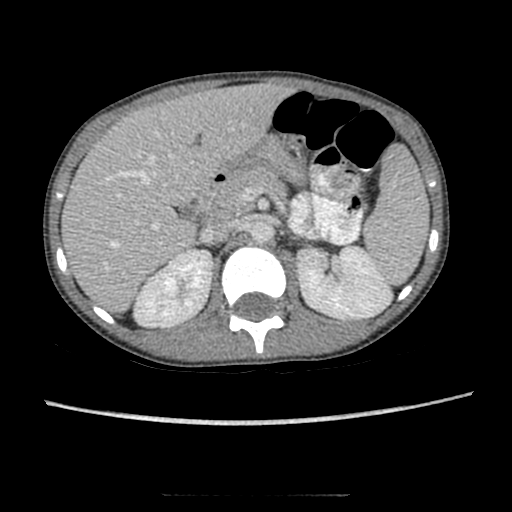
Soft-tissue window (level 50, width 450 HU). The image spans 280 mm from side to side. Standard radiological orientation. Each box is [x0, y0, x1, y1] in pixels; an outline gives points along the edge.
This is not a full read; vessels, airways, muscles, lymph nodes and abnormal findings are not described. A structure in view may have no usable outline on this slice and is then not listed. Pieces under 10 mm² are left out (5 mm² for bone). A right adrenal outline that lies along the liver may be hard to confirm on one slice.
Transverse CT slice, male aged 8, IV and oral contrast given.
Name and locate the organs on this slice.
[{"structure": "vertebral canal", "location": ["outline 249,292 261,293 267,298 269,302 269,312 264,318 260,320 243,318 239,316 235,311 235,302 241,296"]},
{"structure": "liver", "location": ["outline 266,83 291,87 295,91 277,105 263,137 217,169 201,184 191,201 171,206 180,218 196,228 195,241 152,270 139,284 124,311 110,311 97,304 72,271 61,229 68,193 90,149 113,124 136,110 214,88"]},
{"structure": "spleen", "location": ["outline 394,143 403,144 413,156 429,204 428,232 421,258 411,274 397,284 384,274 363,238 364,220 374,209 379,194 380,158 386,148"]},
{"structure": "stomach", "location": ["outline 269,142 285,147 304,163 306,167 306,176 303,182 298,183 290,181 265,165 248,164 238,169 220,188 214,190 209,188 208,182 218,170 253,148"]},
{"structure": "pancreas", "location": ["outline 251,165 264,167 278,176 288,188 289,195 287,199 280,200 265,189 249,184 244,186 238,195 238,199 249,207 228,218 223,218 220,215 216,204 218,193 237,172"]},
{"structure": "duodenum", "location": ["outline 200,198 209,199 215,206 216,215 209,221 198,221 194,218 192,214 192,208 195,202"]},
{"structure": "small bowel", "location": ["outline 328,147 334,148 357,172 367,194 358,234 346,244 300,237 286,223 296,190 307,185 312,155"]},
{"structure": "large bowel", "location": ["outline 301,91 321,98 350,100 367,106 389,122 395,138 384,147 375,163 366,169 351,162 335,144 309,147 300,134 282,133 272,125 282,102"]},
{"structure": "right kidney", "location": ["outline 191,249 205,250 212,258 211,283 204,305 191,318 172,326 140,325 134,318 133,308 144,284 174,257"]},
{"structure": "left kidney", "location": ["outline 349,245 367,251 393,293 391,302 381,312 356,320 338,319 309,306 300,289 295,259 303,248 314,247 327,253 333,261"]},
{"structure": "bone", "location": ["[56, 248, 66, 271]", "[94, 307, 113, 323]", "outline 244,247 265,250 279,262 285,276 285,287 281,295 273,297 261,291 251,291 243,293 233,303 229,303 223,292 222,274 230,256", "outline 275,315 281,319 283,324 278,328 270,328 266,332 263,340 263,348 260,353 256,351 254,340 248,331 243,328 233,331 229,327 229,323 232,316 252,322 260,322 267,318 271,318", "[399, 286, 411, 299]", "[429, 230, 437, 250]"]},
{"structure": "body surface (skin)", "location": ["outline 252,70 299,72 355,86 394,103 417,120 437,152 447,188 449,237 443,265 429,291 405,319 378,340 348,355 321,361 232,367 176,367 143,359 117,347 90,328 68,306 52,281 43,235 44,202 52,171 78,128 113,102 149,86 181,77"]}]